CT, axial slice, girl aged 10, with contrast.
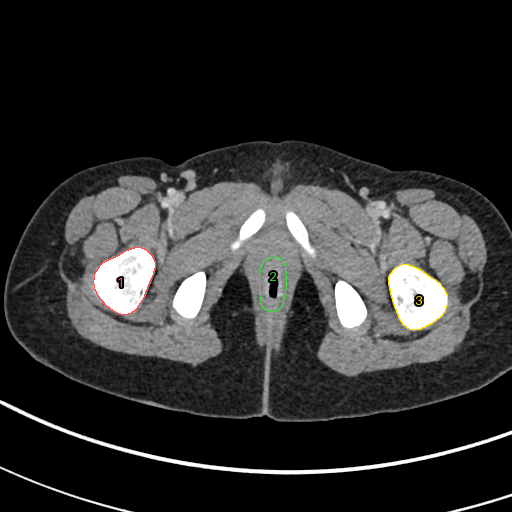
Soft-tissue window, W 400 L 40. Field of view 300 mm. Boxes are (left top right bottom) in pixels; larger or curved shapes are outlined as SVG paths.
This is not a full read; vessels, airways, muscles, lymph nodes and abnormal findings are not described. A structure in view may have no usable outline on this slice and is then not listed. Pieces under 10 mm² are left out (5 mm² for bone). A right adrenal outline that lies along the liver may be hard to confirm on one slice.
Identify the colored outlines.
1: upper right femur
2: rectum
3: upper left femur
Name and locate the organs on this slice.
Rectum at (259 257 286 311); area 4.5 cm². Upper right femur: outline M134 247L146 249L155 261V268L144 297L137 308L131 313L120 314L106 306L97 295L93 284L94 273L102 262Z; area 10.3 cm². The upper left femur is at outline M401 264H408L420 269L439 282L447 294V305L443 314L420 329L413 330L403 325L392 301L388 276L395 267Z; area 9.8 cm². Remaining bones at (173 272 206 318); outline M257 210H262L264 213V220L261 226L254 233L241 240V227L246 220Z; outline M289 212L293 213L303 224L307 232L308 244L313 250L312 253H310L294 237L290 231L286 219V215Z; (335 281 366 328). The body surface (skin) is at outline M287 140L319 144L395 170H418L447 176L472 187L494 205L511 228L510 373L471 393L395 413L297 424L270 419H208L161 411L96 391L42 365L14 338L1 312L2 285L28 222L63 181L82 170L115 160L151 157L175 163L233 144Z.